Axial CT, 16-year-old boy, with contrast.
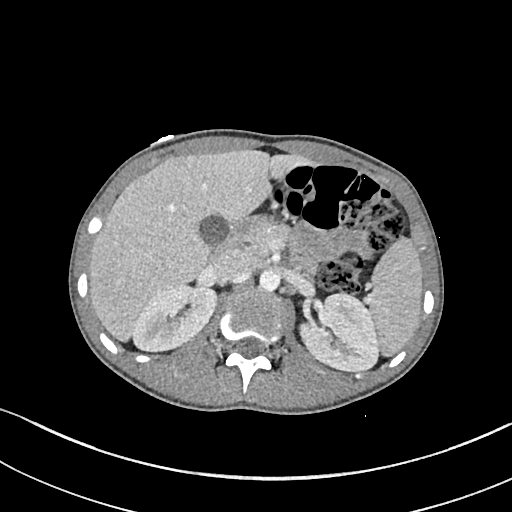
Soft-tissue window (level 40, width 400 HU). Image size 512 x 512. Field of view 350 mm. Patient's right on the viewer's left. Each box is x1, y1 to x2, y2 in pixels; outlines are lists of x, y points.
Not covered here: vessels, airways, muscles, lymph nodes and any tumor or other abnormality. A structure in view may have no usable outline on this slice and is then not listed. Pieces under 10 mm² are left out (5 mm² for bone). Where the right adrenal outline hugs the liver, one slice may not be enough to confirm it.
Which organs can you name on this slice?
Spinal canal, liver, gallbladder, spleen, pancreas, duodenum, small intestine, large intestine, right kidney and left kidney.
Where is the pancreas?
At x1=251 y1=221 x2=290 y2=258.
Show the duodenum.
Outline [258, 213, 264, 213, 267, 215, 268, 218, 267, 220, 260, 223, 250, 235, 249, 242, 251, 253, 250, 254, 239, 249, 220, 251, 220, 248, 229, 238, 235, 226, 241, 220].
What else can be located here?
Spinal canal: x1=238 y1=335 x2=262 y2=358
Liver: outline [241, 150, 262, 151, 270, 158, 279, 154, 296, 155, 315, 162, 293, 163, 280, 176, 269, 175, 267, 195, 235, 221, 221, 211, 202, 214, 197, 219, 195, 233, 200, 243, 212, 252, 208, 263, 193, 279, 168, 285, 149, 297, 139, 308, 128, 339, 116, 339, 98, 318, 89, 287, 92, 246, 115, 201, 137, 177, 170, 158]
Gallbladder: x1=197 y1=213 x2=231 y2=248
Spleen: outline [404, 237, 412, 241, 419, 258, 422, 278, 421, 306, 417, 326, 407, 343, 396, 353, 384, 355, 370, 309, 372, 274, 386, 250]
Small intestine: outline [299, 220, 302, 220, 313, 229, 323, 232, 330, 232, 338, 228, 352, 232, 364, 232, 365, 244, 374, 253, 366, 261, 357, 250, 351, 248, 343, 249, 338, 255, 321, 260, 313, 275, 308, 278, 295, 270, 290, 263, 290, 239, 294, 225]
Large intestine: outline [300, 163, 341, 163, 367, 172, 385, 185, 401, 206, 405, 217, 401, 235, 382, 252, 375, 252, 366, 244, 365, 231, 349, 230, 341, 225, 332, 230, 321, 230, 302, 218, 288, 221, 272, 207, 269, 195, 288, 168]; x1=315 y1=250 x2=365 y2=296
Right kidney: outline [179, 284, 214, 290, 216, 303, 210, 318, 193, 337, 178, 347, 157, 352, 137, 348, 132, 338, 132, 330, 138, 314, 154, 295, 165, 288]
Left kidney: outline [335, 293, 356, 298, 370, 315, 376, 335, 378, 356, 375, 363, 363, 371, 339, 370, 319, 361, 300, 336, 301, 323, 313, 322, 319, 328, 323, 326, 319, 318, 320, 306, 328, 296]
Skeleton: x1=78 y1=274 x2=87 y2=296; x1=88 y1=218 x2=101 y2=233; x1=100 y1=333 x2=117 y2=353; x1=136 y1=355 x2=148 y2=361; outline [227, 314, 230, 315, 228, 326, 233, 332, 238, 333, 250, 330, 259, 334, 264, 339, 261, 339, 254, 335, 248, 335, 233, 340, 228, 339, 223, 334, 220, 326, 222, 318]; outline [234, 352, 238, 353, 245, 359, 253, 359, 262, 355, 269, 361, 271, 366, 269, 369, 256, 369, 251, 375, 245, 391, 243, 389, 242, 374, 239, 367, 237, 365, 229, 366, 226, 364, 228, 356]; x1=390 y1=352 x2=405 y2=366; x1=424 y1=291 x2=433 y2=313
Outer skin contour: outline [212, 129, 327, 138, 384, 162, 413, 186, 437, 241, 443, 272, 443, 304, 428, 346, 397, 380, 371, 395, 315, 413, 286, 415, 253, 409, 203, 411, 174, 405, 142, 391, 115, 373, 92, 351, 76, 321, 68, 286, 72, 247, 86, 209, 114, 171, 136, 153, 166, 136]